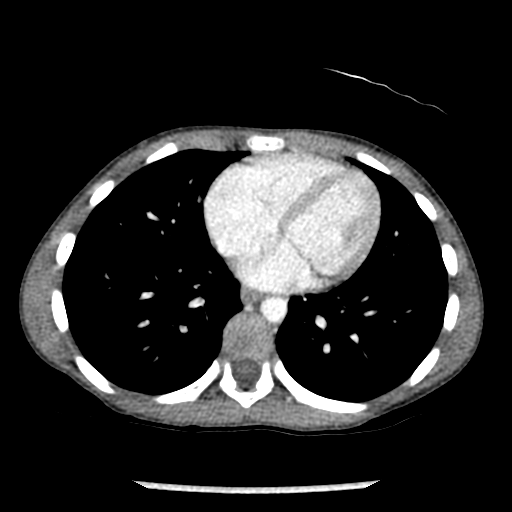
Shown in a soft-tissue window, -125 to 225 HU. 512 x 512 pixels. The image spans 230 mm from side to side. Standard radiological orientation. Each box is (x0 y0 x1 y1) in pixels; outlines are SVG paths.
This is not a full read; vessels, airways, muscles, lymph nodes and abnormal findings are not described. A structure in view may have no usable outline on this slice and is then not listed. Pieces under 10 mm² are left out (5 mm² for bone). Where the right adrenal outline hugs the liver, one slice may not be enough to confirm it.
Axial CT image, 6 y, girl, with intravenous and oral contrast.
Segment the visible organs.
| Label | Position |
|---|---|
| Right lung | outline M186 150L241 153L239 158L230 161L217 173L203 194L198 188L195 197V202L201 206L209 245L239 286L237 296L241 308L223 324L219 349L196 379L171 391L147 393L115 383L83 353L68 319L64 274L78 235L94 209L133 174Z with a hole M150 207L162 219L161 223L145 217L143 210Z with a hole M142 289H151L156 295L138 302L135 299Z with a hole M194 295H202L206 299L210 317L207 325L200 308L188 310L185 306Z with a hole M146 317L151 320L149 326L137 330L135 324Z |
| Heart | outline M271 152L308 154L351 164L370 178L380 198L378 227L363 263L351 275L322 291H262L234 272L208 236L203 200L211 183L226 167L244 158Z |
| Spinal canal | (233 359 258 388) |
| Esophagus | (240 285 263 304) |
| Left lung | outline M365 167L400 184L431 224L445 269L447 299L439 331L411 373L378 395L348 401L321 395L297 381L278 352L276 337L293 298L313 301L331 292L350 279L372 251L382 224V197Z with a hole M373 307L379 311L373 317L361 315L362 311Z with a hole M315 313L322 314L328 321L325 332L314 325Z with a hole M351 331L360 336V345L368 360L347 337Z with a hole M323 341L331 344L330 354L321 352Z |
| Skeleton | (51 291 67 330); (56 234 74 264); (77 358 111 392); (90 181 113 205); (147 143 176 162); outline M214 361H216L219 366L218 372L215 377L194 399L177 403H164L160 401V398L162 396L185 388L198 380L209 369Z; outline M266 363L269 367L271 381L273 384L270 390L264 396L257 399L248 407H244L236 399L230 396L224 391L220 385L225 366L227 364L230 369L231 376L235 382L234 389L238 392H254L256 390V384L262 374L263 366Z; (247 136 282 150); outline M278 361L281 363L286 372L299 385L308 391L331 400L359 404L362 406L361 409L355 412L339 413L316 408L309 404L299 401L276 375L275 365Z; (357 153 389 173); (411 350 438 384); (415 193 436 218); (442 245 457 274); (444 295 459 329) |
| Outer skin contour | outline M195 125L309 128L340 132L379 146L418 172L456 222L481 285L482 329L477 346L465 366L423 397L365 423L331 434L300 435L261 429L216 431L149 423L110 408L44 361L28 342L19 316L20 285L41 238L74 196L119 154L160 132Z |